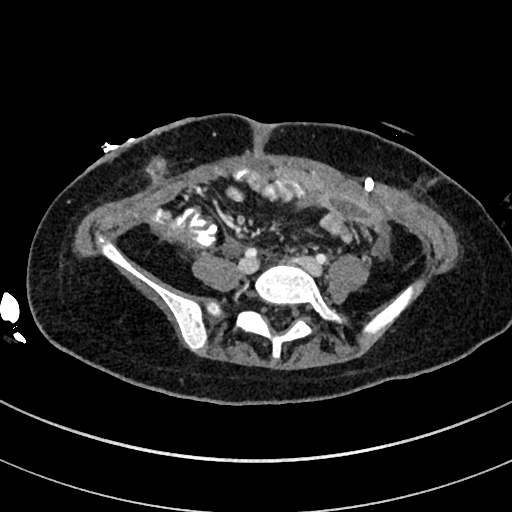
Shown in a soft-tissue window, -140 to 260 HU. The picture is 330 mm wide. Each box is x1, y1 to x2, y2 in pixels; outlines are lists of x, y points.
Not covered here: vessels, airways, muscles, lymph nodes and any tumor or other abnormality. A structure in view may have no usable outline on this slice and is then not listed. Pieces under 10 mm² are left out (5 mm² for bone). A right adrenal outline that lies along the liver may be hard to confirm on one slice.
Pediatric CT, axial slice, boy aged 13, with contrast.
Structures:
| Structure | Location |
|---|---|
| Small bowel | outline [190, 207, 195, 208, 202, 218, 212, 222, 216, 226, 217, 229, 214, 233, 216, 240, 212, 247, 199, 246, 195, 244, 186, 235, 177, 232, 166, 225, 157, 223, 152, 219, 151, 216, 151, 213, 154, 210, 162, 208, 167, 210, 174, 218]; x1=225 y1=185 x2=243 y2=201; outline [242, 166, 266, 170, 286, 167, 309, 172, 319, 176, 326, 182, 327, 191, 316, 203, 311, 203, 297, 210, 295, 208, 295, 198, 287, 201, 282, 201, 279, 198, 271, 200, 256, 193, 245, 179, 241, 181, 233, 179, 232, 173]; outline [326, 214, 331, 214, 347, 227, 351, 234, 351, 240, 349, 242, 344, 241, 338, 236, 327, 231, 320, 225, 320, 220] |
| Bone | outline [108, 244, 113, 246, 119, 254, 144, 277, 173, 294, 191, 300, 199, 307, 201, 323, 205, 333, 205, 339, 201, 346, 196, 348, 190, 346, 182, 334, 174, 313, 154, 288, 116, 263, 104, 253, 103, 247]; x1=209 y1=304 x2=218 y2=313; outline [248, 311, 259, 314, 268, 329, 270, 334, 269, 337, 252, 331, 247, 331, 237, 324, 238, 316, 242, 312]; outline [276, 266, 296, 268, 309, 276, 327, 308, 339, 319, 322, 316, 308, 301, 277, 303, 262, 297, 256, 289, 256, 282, 261, 275]; outline [298, 321, 302, 321, 309, 327, 309, 333, 291, 340, 282, 341, 279, 347, 279, 354, 277, 357, 275, 357, 273, 354, 274, 350, 272, 339, 277, 336, 283, 336]; outline [409, 288, 411, 288, 411, 294, 406, 304, 400, 311, 390, 321, 374, 332, 367, 331, 366, 327] |
| Body surface (skin) | outline [220, 113, 238, 114, 264, 122, 329, 122, 369, 130, 405, 145, 438, 168, 482, 204, 510, 238, 510, 328, 465, 357, 421, 375, 394, 379, 325, 400, 256, 406, 220, 405, 145, 389, 96, 369, 56, 347, 35, 322, 26, 286, 30, 247, 46, 210, 90, 165, 122, 148, 133, 138, 180, 118] |